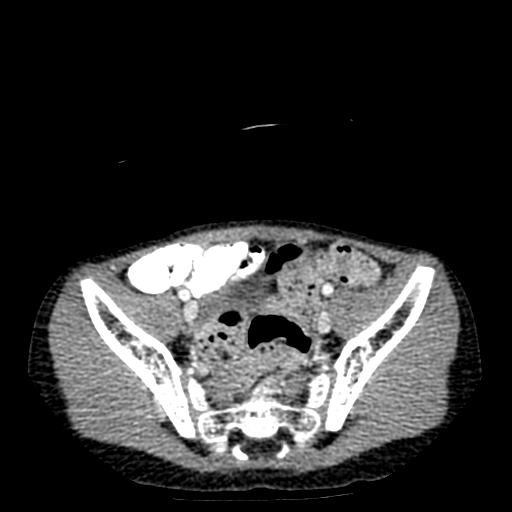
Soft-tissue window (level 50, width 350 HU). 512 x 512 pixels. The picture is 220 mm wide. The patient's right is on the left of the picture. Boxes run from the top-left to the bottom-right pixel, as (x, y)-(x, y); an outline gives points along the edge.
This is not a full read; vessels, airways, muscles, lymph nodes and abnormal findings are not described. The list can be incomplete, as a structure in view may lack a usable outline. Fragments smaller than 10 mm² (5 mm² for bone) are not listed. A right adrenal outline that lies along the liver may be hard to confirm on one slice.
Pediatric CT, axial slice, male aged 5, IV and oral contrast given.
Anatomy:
[{"structure": "small intestine", "location": ["outline (232, 241) (259, 244) (266, 249) (260, 269) (245, 281) (208, 289) (194, 298) (186, 286) (173, 286) (160, 293) (147, 294) (134, 287) (128, 279) (126, 271) (132, 262) (163, 246) (188, 242) (206, 251)"]},
{"structure": "large intestine", "location": ["outline (338, 240) (352, 244) (375, 259) (383, 268) (382, 279) (368, 287) (353, 287) (333, 280) (323, 282) (319, 288) (315, 347) (303, 365) (293, 373) (262, 378) (239, 396) (216, 396) (210, 388) (212, 371) (196, 350) (199, 329) (222, 308) (251, 310) (275, 294) (278, 284) (266, 275) (264, 269) (271, 248) (282, 243)"]},
{"structure": "urinary bladder", "location": ["outline (261, 280) (269, 280) (272, 282) (274, 289) (268, 298) (253, 307) (246, 308) (241, 306) (225, 305) (212, 310) (202, 307) (200, 304) (200, 296) (203, 293) (231, 285) (251, 283)"]},
{"structure": "bones", "location": ["outline (85, 279) (92, 280) (130, 320) (168, 350) (181, 372) (179, 379) (193, 424) (193, 437) (179, 433) (153, 392) (100, 336) (83, 296) (81, 282)", "(188, 379)-(206, 410)", "outline (210, 411) (215, 412) (209, 416) (209, 418) (212, 420) (213, 425) (212, 426) (208, 422) (204, 422) (203, 434) (207, 438) (211, 438) (212, 436) (225, 436) (226, 438) (223, 442) (224, 449) (222, 451) (217, 450) (218, 443) (216, 441) (209, 442) (202, 437) (202, 434) (198, 428) (199, 416)", "outline (261, 397) (264, 401) (274, 401) (282, 406) (287, 406) (290, 408) (283, 409) (276, 406) (269, 408) (270, 414) (276, 418) (279, 424) (283, 422) (286, 424) (279, 425) (272, 434) (262, 437) (250, 436) (237, 426) (230, 428) (226, 427) (228, 424) (233, 422) (240, 424) (240, 419) (243, 418) (247, 413) (246, 409) (239, 409) (234, 412) (227, 410) (231, 408) (237, 408) (249, 402) (253, 398) (257, 400)", "(233, 446)-(247, 460)", "(278, 446)-(288, 457)", "outline (322, 374) (326, 375) (329, 380) (325, 399) (321, 405) (311, 408) (319, 416) (319, 425) (309, 437) (303, 441) (298, 441) (295, 439) (297, 432) (310, 432) (316, 425) (314, 417) (307, 413) (304, 409) (308, 407) (309, 399) (311, 396) (310, 384) (313, 380)", "outline (418, 266) (433, 270) (431, 284) (418, 318) (372, 372) (341, 426) (336, 430) (326, 429) (327, 411) (337, 377) (334, 365) (343, 348) (390, 307)"]},
{"structure": "skin surface", "location": ["outline (260, 218) (326, 224) (421, 248) (445, 261) (464, 289) (477, 329) (480, 370) (473, 389) (455, 415) (428, 444) (396, 469) (368, 481) (309, 492) (198, 493) (149, 485) (123, 474) (91, 451) (66, 427) (32, 377) (28, 359) (30, 337) (44, 295) (64, 270) (84, 258) (197, 224)"]}]